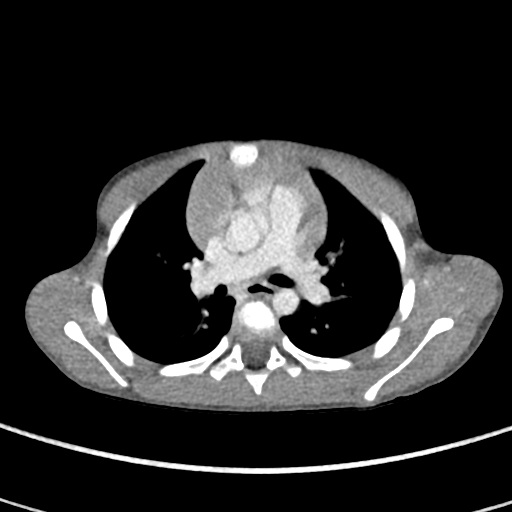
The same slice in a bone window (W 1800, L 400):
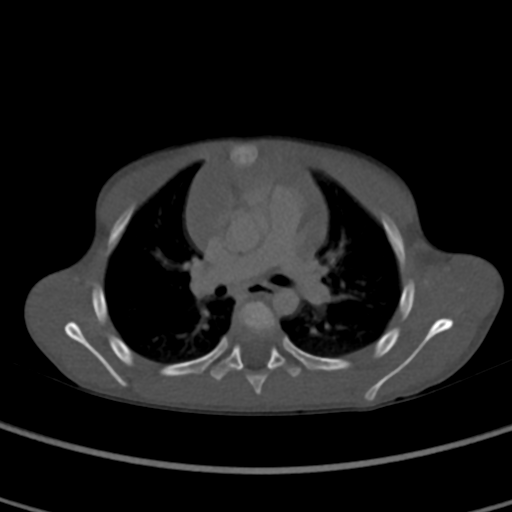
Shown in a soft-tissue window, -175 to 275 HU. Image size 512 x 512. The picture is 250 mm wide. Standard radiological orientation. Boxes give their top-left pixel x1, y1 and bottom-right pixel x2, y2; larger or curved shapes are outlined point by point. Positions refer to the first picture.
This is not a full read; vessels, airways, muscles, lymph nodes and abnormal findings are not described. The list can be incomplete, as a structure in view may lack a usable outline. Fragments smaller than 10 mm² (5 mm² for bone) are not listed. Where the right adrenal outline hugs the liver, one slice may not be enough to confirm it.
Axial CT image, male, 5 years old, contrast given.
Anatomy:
[{"structure": "right lung", "location": ["outline [194, 163, 199, 163, 199, 167, 187, 190, 183, 226, 196, 253, 179, 266, 189, 274, 189, 290, 201, 316, 191, 334, 209, 327, 210, 312, 204, 303, 215, 296, 218, 287, 224, 287, 223, 296, 231, 298, 234, 303, 229, 327, 212, 349, 191, 359, 163, 363, 137, 353, 122, 338, 108, 312, 104, 277, 108, 259, 135, 212, 171, 178]"]},
{"structure": "thymus", "location": ["outline [269, 155, 295, 162, 311, 179, 325, 209, 323, 237, 316, 240, 310, 233, 312, 211, 304, 192, 282, 179, 266, 177, 250, 182, 240, 191, 228, 219, 201, 249, 187, 225, 188, 200, 200, 170, 211, 158, 217, 156, 224, 156, 245, 170]"]},
{"structure": "heart", "location": ["outline [266, 179, 290, 184, 304, 195, 310, 214, 307, 237, 292, 258, 274, 269, 253, 275, 225, 272, 207, 260, 206, 246, 232, 216, 242, 192, 252, 183]"]},
{"structure": "spinal canal", "location": ["outline [252, 340, 259, 340, 263, 342, 268, 349, 268, 358, 261, 365, 249, 364, 245, 362, 243, 359, 244, 347]"]},
{"structure": "esophagus", "location": ["x1=244 y1=281 x2=276 y2=296"]},
{"structure": "left lung", "location": ["outline [317, 173, 336, 182, 381, 226, 395, 256, 401, 290, 391, 318, 374, 341, 334, 356, 305, 351, 290, 339, 280, 324, 283, 318, 294, 316, 305, 304, 322, 313, 327, 304, 346, 297, 342, 293, 334, 295, 324, 282, 343, 252, 344, 241, 337, 249, 320, 255, 319, 251, 327, 241, 329, 212, 316, 182]"]},
{"structure": "skeleton", "location": ["outline [69, 321, 74, 321, 79, 326, 87, 341, 101, 354, 126, 383, 126, 385, 121, 385, 110, 374, 104, 365, 86, 347, 79, 342, 73, 340, 65, 333, 64, 326]", "outline [94, 283, 100, 286, 105, 300, 106, 318, 103, 324, 101, 324, 97, 320, 92, 305, 92, 291, 94, 288]", "outline [132, 205, 133, 209, 127, 222, 113, 246, 106, 253, 108, 250, 108, 240, 110, 233, 115, 222]", "outline [108, 334, 113, 335, 121, 340, 131, 352, 133, 357, 131, 365, 127, 365, 124, 363, 113, 352, 109, 343]", "outline [224, 337, 227, 338, 227, 347, 200, 373, 189, 373, 179, 376, 166, 376, 160, 372, 166, 366, 182, 362, 188, 362, 205, 356, 210, 353]", "outline [236, 345, 238, 345, 240, 348, 240, 357, 243, 367, 240, 370, 230, 369, 219, 380, 217, 380, 210, 374, 211, 370, 214, 369, 228, 357, 232, 352, 234, 346]", "outline [242, 145, 254, 146, 257, 151, 255, 159, 249, 165, 237, 165, 231, 158, 231, 152, 234, 147]", "outline [258, 301, 262, 302, 269, 309, 275, 321, 274, 325, 270, 329, 263, 329, 259, 332, 253, 330, 251, 327, 248, 327, 240, 321, 238, 316, 238, 313, 245, 304]", "x1=246 y1=373 x2=267 y2=394", "x1=267 y1=347 x2=285 y2=370", "outline [285, 336, 296, 348, 307, 354, 320, 358, 342, 359, 349, 362, 350, 365, 345, 369, 329, 371, 321, 369, 309, 369, 284, 348, 282, 344, 282, 339]", "x1=287 y1=367 x2=300 y2=376", "outline [442, 317, 448, 317, 453, 320, 453, 325, 448, 330, 440, 332, 429, 339, 406, 365, 388, 378, 380, 386, 373, 399, 366, 399, 364, 396, 365, 393, 375, 383, 402, 363, 420, 344, 431, 325, 437, 319]", "outline [395, 327, 399, 328, 399, 335, 394, 345, 389, 351, 382, 356, 374, 357, 375, 346, 377, 342, 384, 334]", "outline [381, 213, 384, 213, 392, 220, 402, 238, 405, 251, 405, 264, 403, 268, 384, 227]", "outline [410, 279, 413, 281, 414, 284, 414, 301, 407, 317, 403, 320, 400, 311, 400, 299, 404, 286]"]},
{"structure": "outer skin contour", "location": ["outline [222, 138, 291, 138, 315, 142, 362, 154, 388, 168, 409, 191, 421, 228, 432, 244, 447, 252, 479, 258, 499, 277, 499, 306, 471, 356, 449, 376, 413, 395, 366, 406, 278, 411, 189, 409, 151, 403, 95, 391, 65, 375, 38, 346, 28, 328, 26, 305, 34, 287, 84, 255, 94, 236, 100, 194, 117, 172, 161, 150]"]}]